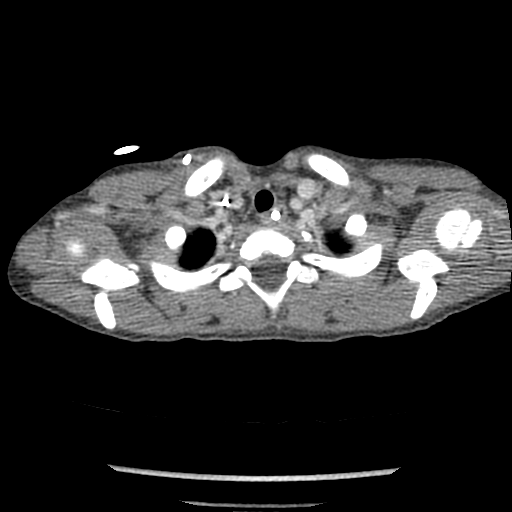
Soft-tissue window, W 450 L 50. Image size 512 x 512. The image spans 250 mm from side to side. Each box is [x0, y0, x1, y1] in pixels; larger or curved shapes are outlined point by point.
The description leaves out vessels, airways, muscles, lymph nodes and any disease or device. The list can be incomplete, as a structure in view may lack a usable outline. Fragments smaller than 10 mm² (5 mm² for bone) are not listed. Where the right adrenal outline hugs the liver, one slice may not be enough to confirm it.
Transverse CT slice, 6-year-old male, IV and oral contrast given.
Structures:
The right lung is at [182, 230, 213, 267]; about 2.1 cm² on this slice. The spinal canal is at [252, 255, 285, 287]. Esophagus: [268, 207, 282, 223]. Left lung at [334, 243, 345, 251]. Skeleton at [82, 259, 138, 289]; [94, 293, 115, 328]; outline 154,262 162,265 171,265 175,269 184,272 196,272 216,264 228,263 229,266 225,271 213,280 192,289 187,289 180,292 165,288 159,283 152,268; [165, 226, 185, 248]; outline 212,160 217,160 221,163 220,174 218,178 211,185 197,195 194,196 186,193 186,183 189,177 197,169; outline 293,261 297,261 301,266 304,266 308,269 313,268 317,272 317,279 308,283 299,281 296,276 275,307 272,307 262,299 250,287 248,284 249,281 241,277 238,279 242,284 238,288 232,290 220,289 220,280 241,265 246,267 249,271 251,275 251,279 249,280 250,282 255,284 263,292 274,295 288,278 286,275 288,267; [240, 229, 294, 260]; [303, 232, 309, 239]; outline 374,244 379,244 380,246 380,258 375,267 360,276 348,276 330,269 325,269 308,261 305,261 303,258 303,256 307,254 319,254 340,259 355,255; outline 315,155 324,156 339,164 346,172 347,183 340,184 333,182 317,172 311,166 309,161; [345, 215, 366, 235]; outline 422,249 431,251 444,262 448,268 444,272 434,273 431,276 436,285 436,294 424,312 419,317 413,318 410,314 420,284 415,280 411,281 405,276 399,269 398,262 401,257; [435, 209, 482, 249]. Outer skin contour: outline 200,146 223,148 250,164 260,166 299,147 320,146 369,158 431,158 464,168 510,208 510,290 419,331 337,341 128,341 71,323 29,303 14,290 8,275 12,253 22,235 55,204 111,168 128,162 158,160.